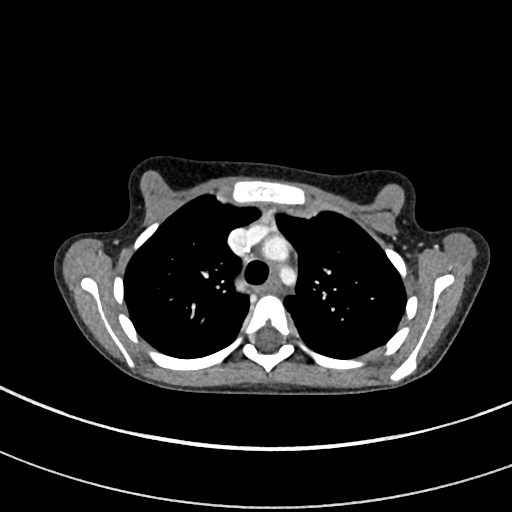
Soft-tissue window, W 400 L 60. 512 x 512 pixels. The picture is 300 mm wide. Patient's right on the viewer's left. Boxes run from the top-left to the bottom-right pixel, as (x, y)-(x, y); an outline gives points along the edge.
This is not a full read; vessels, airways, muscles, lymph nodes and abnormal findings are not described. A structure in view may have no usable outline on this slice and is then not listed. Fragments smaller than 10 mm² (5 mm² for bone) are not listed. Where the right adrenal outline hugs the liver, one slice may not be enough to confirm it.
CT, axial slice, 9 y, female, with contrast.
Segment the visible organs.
| Organ or tissue | Where |
|---|---|
| Vertebral canal | (254, 326)-(281, 352) |
| Right lung | outline (205, 195) (214, 197) (222, 205) (255, 208) (259, 213) (248, 223) (233, 228) (226, 238) (229, 249) (240, 261) (239, 271) (232, 280) (234, 289) (247, 297) (249, 305) (239, 330) (228, 345) (201, 357) (175, 357) (154, 347) (137, 331) (124, 297) (124, 276) (134, 254) (160, 226) (184, 205) |
| Left lung | outline (321, 212) (334, 212) (358, 225) (384, 252) (405, 291) (404, 310) (394, 333) (381, 345) (354, 357) (330, 357) (309, 347) (284, 305) (285, 299) (296, 292) (298, 253) (279, 227) (277, 218) (283, 214) (308, 220) |
| Thymus | (254, 208)-(275, 226) |
| Esophagus | (259, 275)-(283, 295) |
| Bone | outline (86, 277) (92, 279) (96, 283) (99, 302) (101, 305) (101, 310) (103, 312) (103, 316) (129, 356) (133, 364) (131, 366) (118, 345) (110, 335) (98, 309) (96, 299) (90, 292) (85, 290) (81, 286) (81, 281); (113, 277)-(123, 303); (119, 314)-(137, 342); (134, 224)-(157, 247); outline (239, 338) (239, 343) (222, 360) (210, 366) (195, 370) (174, 370) (162, 367) (157, 364) (150, 355) (151, 352) (155, 352) (172, 358) (185, 360) (203, 358) (228, 347); (233, 181)-(304, 203); outline (246, 344) (251, 344) (255, 348) (256, 352) (262, 355) (276, 354) (280, 348) (286, 344) (291, 345) (293, 347) (293, 351) (287, 357) (274, 365) (269, 371) (267, 371) (262, 365) (249, 358) (244, 353) (243, 348); outline (269, 295) (277, 298) (280, 301) (283, 307) (288, 332) (284, 335) (272, 324) (271, 320) (268, 318) (262, 326) (252, 333) (248, 333) (246, 329) (250, 323) (256, 304) (263, 297); outline (310, 352) (337, 360) (351, 360) (360, 362) (361, 365) (345, 369) (325, 367) (320, 365); (386, 249)-(405, 275); outline (405, 327) (408, 329) (408, 332) (404, 340) (393, 353) (387, 354) (386, 352) (388, 342) (395, 334); outline (448, 274) (452, 275) (454, 280) (439, 293) (437, 301) (435, 303) (431, 323) (423, 337) (423, 340) (415, 357) (415, 368) (411, 372) (397, 380) (392, 379) (391, 376) (415, 349) (428, 323) (434, 299) (435, 281) (439, 277); (406, 296)-(417, 318) |
| Body surface (skin) | outline (164, 155) (260, 162) (326, 174) (380, 169) (404, 176) (414, 191) (417, 218) (425, 227) (469, 228) (484, 239) (489, 251) (487, 271) (481, 286) (441, 360) (429, 373) (410, 385) (360, 396) (181, 392) (149, 385) (122, 372) (89, 342) (76, 324) (58, 288) (54, 264) (58, 250) (71, 237) (103, 232) (120, 225) (128, 213) (128, 187) (133, 171) (143, 161) |